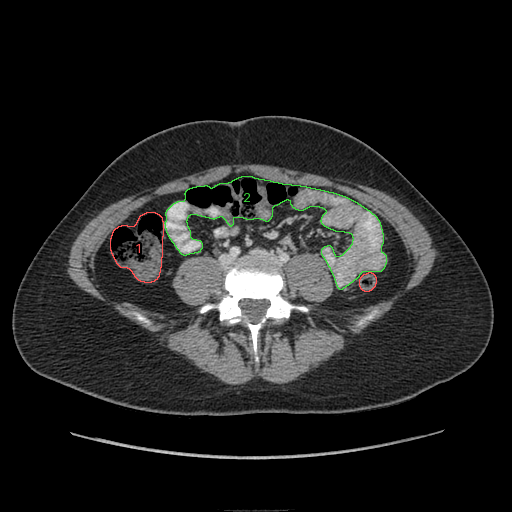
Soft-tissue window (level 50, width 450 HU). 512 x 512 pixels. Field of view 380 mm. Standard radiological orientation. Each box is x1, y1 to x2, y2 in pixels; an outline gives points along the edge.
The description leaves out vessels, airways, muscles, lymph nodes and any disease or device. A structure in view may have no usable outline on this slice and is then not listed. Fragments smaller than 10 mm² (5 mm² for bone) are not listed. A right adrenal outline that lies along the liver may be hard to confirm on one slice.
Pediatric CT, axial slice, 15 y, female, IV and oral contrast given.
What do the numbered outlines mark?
1: large intestine
2: small intestine
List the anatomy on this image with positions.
- Large intestine: outline [146, 212, 159, 214, 163, 221, 161, 267, 157, 279, 151, 282, 140, 281, 128, 268, 120, 267, 110, 250, 110, 238, 113, 230, 121, 225, 133, 226, 139, 216]; x1=359 y1=272 x2=376 y2=291
- Small intestine: outline [241, 176, 320, 189, 357, 202, 380, 222, 383, 233, 381, 251, 386, 255, 384, 268, 381, 271, 363, 271, 339, 289, 321, 249, 330, 245, 339, 256, 352, 243, 352, 235, 324, 226, 320, 221, 326, 211, 323, 208, 310, 206, 298, 210, 287, 199, 272, 208, 268, 221, 234, 217, 230, 226, 221, 216, 213, 219, 189, 215, 186, 221, 190, 236, 200, 240, 202, 248, 198, 252, 181, 254, 166, 232, 166, 210, 173, 203, 183, 201, 189, 188, 204, 185, 211, 188]
- Skeleton: x1=201 y1=305 x2=212 y2=312; outline [232, 270, 252, 273, 262, 272, 271, 276, 280, 276, 283, 284, 276, 294, 292, 306, 289, 310, 288, 317, 266, 317, 267, 309, 271, 304, 267, 298, 245, 297, 238, 300, 237, 304, 241, 314, 234, 318, 238, 321, 232, 323, 228, 319, 221, 320, 218, 306, 225, 298, 232, 297, 225, 287, 225, 278]; x1=249 y1=324 x2=260 y2=349
- Outer skin contour: outline [260, 116, 302, 118, 355, 137, 396, 168, 451, 225, 476, 260, 491, 295, 491, 333, 478, 359, 455, 377, 411, 399, 377, 409, 341, 414, 158, 415, 94, 399, 53, 383, 32, 370, 18, 349, 12, 327, 18, 289, 45, 240, 97, 177, 130, 147, 168, 128, 202, 120, 232, 122]